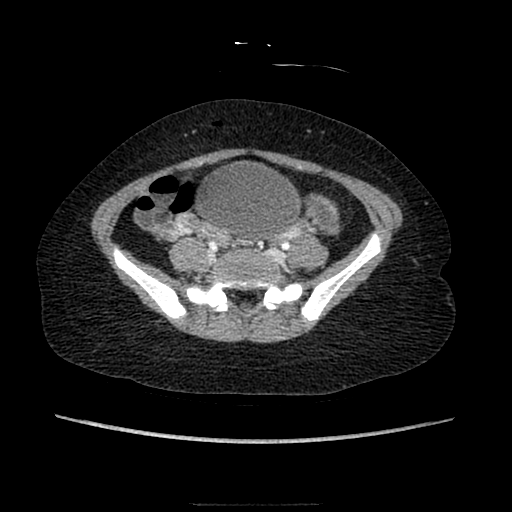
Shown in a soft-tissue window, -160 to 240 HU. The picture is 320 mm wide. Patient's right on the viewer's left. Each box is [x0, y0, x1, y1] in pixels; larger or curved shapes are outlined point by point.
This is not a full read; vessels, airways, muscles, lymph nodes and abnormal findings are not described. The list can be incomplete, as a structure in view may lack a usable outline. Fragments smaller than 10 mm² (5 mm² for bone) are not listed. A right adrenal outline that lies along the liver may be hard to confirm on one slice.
Axial CT image, girl aged 7, contrast-enhanced.
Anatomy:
- Small intestine: outline 167,174 189,178 195,184 192,204 192,210 197,220 195,229 193,233 173,242 164,241 142,230 133,220 134,206 143,191 152,181; 13.2 cm²
- Urinary bladder: outline 244,161 271,168 293,185 299,199 299,212 294,223 284,232 267,238 247,237 210,223 196,211 196,193 202,180 221,166; 24.4 cm²
- Large intestine: outline 200,223 207,224 224,232 228,236 228,242 225,245 220,245 212,239 199,235 196,231 196,228 197,225; [306, 194, 339, 234]; 5.6 cm²
- Bones: outline 115,250 119,251 127,260 143,272 172,289 185,312 182,315 173,318 163,311 149,293 116,264 114,258; outline 220,283 225,284 220,288 226,297 225,303 227,308 223,311 218,311 207,303 196,303 192,301 187,295 187,290 189,288 197,288 206,294 216,284; outline 293,284 298,284 301,286 301,293 296,299 290,301 283,300 279,303 275,303 275,307 273,309 270,309 266,306 263,301 264,295 271,287 275,287 281,292 283,292 288,286; outline 374,234 378,237 379,240 379,252 362,264 339,286 316,319 309,320 305,317 302,313 302,308 311,296 314,289 322,282 346,268 364,250
- Skin surface: outline 227,98 290,104 349,124 385,146 431,194 449,231 450,251 443,273 455,306 451,332 431,358 404,373 330,395 195,395 153,389 100,375 73,365 54,352 42,326 36,256 42,234 58,206 101,160 142,128 184,108